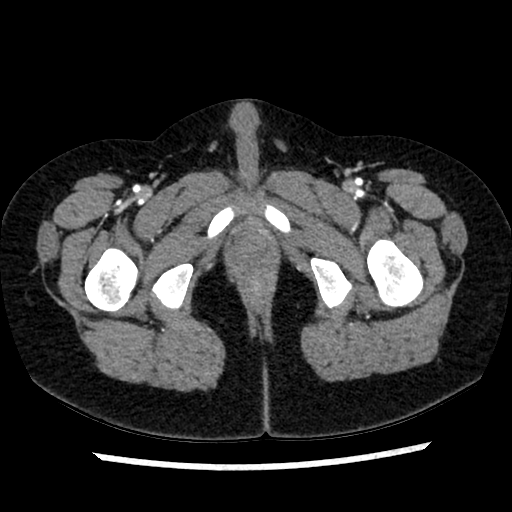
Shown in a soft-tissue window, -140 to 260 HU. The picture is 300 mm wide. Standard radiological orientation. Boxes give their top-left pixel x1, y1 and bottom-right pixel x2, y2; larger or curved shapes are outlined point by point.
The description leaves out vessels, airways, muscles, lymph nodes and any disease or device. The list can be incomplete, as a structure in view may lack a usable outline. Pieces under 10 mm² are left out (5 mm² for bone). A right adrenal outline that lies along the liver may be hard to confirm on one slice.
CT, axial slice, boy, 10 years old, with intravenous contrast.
Outlined structures:
[{"structure": "right proximal femur", "location": ["x1=84 y1=248 x2=137 y2=311"], "area": "8.2 cm²"},
{"structure": "left proximal femur", "location": ["outline [378, 240, 392, 241, 421, 274, 421, 290, 416, 296, 403, 304, 392, 306, 385, 303, 381, 299, 376, 284, 368, 270, 366, 257, 371, 246]"], "area": "8.9 cm²"},
{"structure": "other bones", "location": ["x1=152 y1=264 x2=193 y2=308", "outline [228, 207, 233, 212, 233, 217, 221, 231, 214, 236, 209, 237, 208, 228, 211, 221, 215, 215]", "x1=265 y1=205 x2=289 y2=231", "x1=310 y1=258 x2=351 y2=307"]},
{"structure": "skin surface", "location": ["outline [240, 98, 269, 102, 346, 136, 380, 134, 421, 142, 456, 159, 487, 186, 510, 221, 510, 298, 489, 358, 471, 387, 420, 415, 356, 435, 309, 441, 261, 438, 233, 443, 192, 443, 148, 437, 112, 427, 64, 405, 36, 383, 22, 358, 1, 298, 1, 216, 17, 190, 40, 167, 73, 148, 104, 139, 152, 138, 197, 110]"]}]